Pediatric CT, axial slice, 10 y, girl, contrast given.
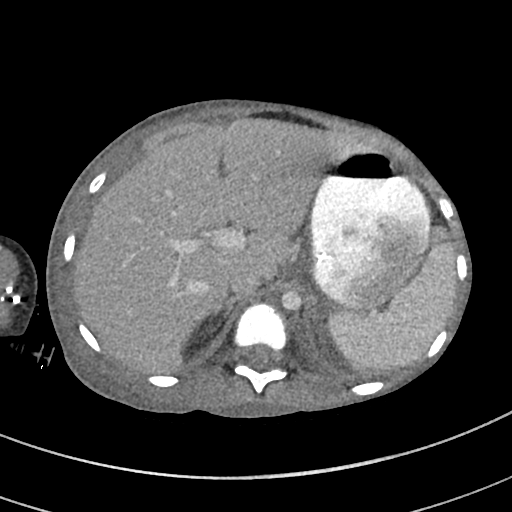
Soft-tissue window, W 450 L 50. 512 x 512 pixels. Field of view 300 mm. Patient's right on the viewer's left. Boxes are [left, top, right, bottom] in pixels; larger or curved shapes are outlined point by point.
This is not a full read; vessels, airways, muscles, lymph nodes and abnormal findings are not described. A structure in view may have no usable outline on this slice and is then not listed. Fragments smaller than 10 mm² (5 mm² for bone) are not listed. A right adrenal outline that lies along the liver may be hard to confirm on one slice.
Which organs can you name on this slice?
Liver, right adrenal gland, spinal canal, stomach, left adrenal gland and spleen.
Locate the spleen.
Outline 432,225 446,227 454,245 456,283 446,322 425,354 408,365 381,374 355,370 334,342 328,315 338,311 367,316 386,312 393,297 415,278 424,264 432,244.
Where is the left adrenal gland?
At [308, 296, 318, 305].
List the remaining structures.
Liver: outline 241,118 274,120 339,134 371,149 331,160 324,166 295,236 289,261 267,281 250,272 233,275 227,281 227,295 182,341 178,349 181,359 178,367 157,373 134,369 102,349 80,309 75,265 92,214 107,189 144,155 200,130 227,128
Right adrenal gland: [219, 294, 239, 313]
Spinal canal: [247, 344, 273, 369]
Stomach: outline 374,149 394,157 410,171 431,208 432,219 429,248 413,277 384,306 362,311 334,303 315,287 308,264 308,230 314,195 326,169 348,156
Bones: [64, 236, 74, 259]; [79, 325, 99, 350]; [90, 174, 104, 192]; [149, 376, 177, 386]; outline 240,365 246,366 260,374 276,369 285,372 285,375 280,379 271,380 267,382 258,392 247,376 239,374 235,371 235,369; [236, 304, 285, 349]; [353, 382, 382, 394]; [428, 331, 446, 356]; [439, 199, 452, 218]; [457, 256, 466, 278]
Skin surface: outline 225,98 304,106 382,128 413,151 451,199 469,250 469,296 459,325 445,350 429,368 405,386 346,407 279,417 233,419 197,411 150,413 104,397 85,385 63,358 52,322 43,308 35,312 17,337 1,338 1,236 17,243 35,262 41,263 66,195 83,170 106,146 138,122 162,110